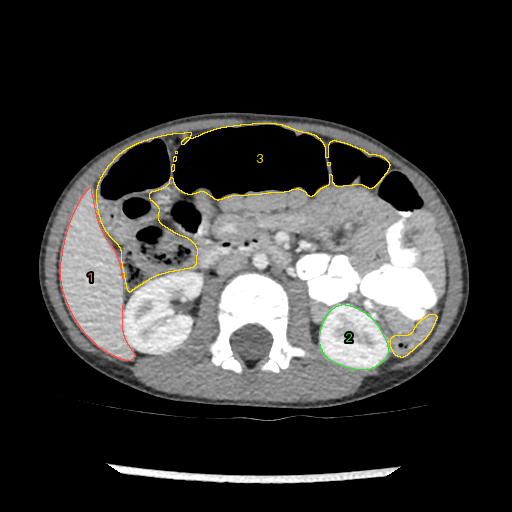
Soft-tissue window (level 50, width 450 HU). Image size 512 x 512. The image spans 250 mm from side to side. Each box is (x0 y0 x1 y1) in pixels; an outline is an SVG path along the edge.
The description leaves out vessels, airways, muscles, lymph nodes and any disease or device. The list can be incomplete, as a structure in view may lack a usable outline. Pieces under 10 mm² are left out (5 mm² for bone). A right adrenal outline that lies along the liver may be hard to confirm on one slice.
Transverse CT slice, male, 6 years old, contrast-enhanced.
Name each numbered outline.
1: liver
2: left kidney
3: large intestine
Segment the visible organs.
| Organ or tissue | Where |
|---|---|
| Liver | outline M89 187L99 225L120 263L123 278L122 330L135 355L131 360L120 359L98 347L74 319L62 291L60 261L66 231L80 198Z |
| Duodenum | outline M256 232H263L267 234L275 244L290 254L292 258L284 267H276L272 263L268 254L259 249L248 255L238 253L225 254L209 268H204L199 265L198 256L206 246L224 239L237 240Z |
| Small intestine | outline M393 169H400L407 175L433 217L445 264V289L438 309L424 315L404 333L391 330L373 311L355 302L336 303L319 324L313 322L307 286L295 268L299 257L314 253L319 248L320 243L312 237L275 229H257L227 238L194 236L179 230L169 216L173 202L199 194L216 204L233 197L294 191L313 198L326 188L361 187L372 191Z |
| Large intestine | outline M252 123L282 124L314 134L323 142L326 157L329 142L336 140L369 154L380 155L390 165L372 188L361 184L336 186L330 174L329 184L312 196L297 188L284 192L232 195L217 200L203 191L184 193L175 186L171 177L165 187L152 191L149 197L159 208V221L195 244L196 264L156 275L129 292L120 248L105 231L97 209L96 189L107 166L123 150L149 138L184 132H191L192 138L216 128Z; outline M428 314H435L437 318L431 331L426 338L407 355L403 357L395 355L390 347V338L394 335L409 334L416 324Z |
| Right kidney | outline M181 272H193L202 278V286L194 299L182 301L175 297L171 300L175 314H186L192 319L188 335L180 345L166 353L152 354L137 350L128 341L124 330V312L129 299L146 283L161 276Z |
| Left kidney | outline M341 304L350 305L365 312L383 333L388 353L385 359L375 367L352 369L331 361L322 352L319 344L322 322L332 308Z |
| Skeleton | outline M244 274H258L271 279L281 286L287 297L286 340L293 348L303 350L304 354L293 355L288 366L277 372L262 368L270 359L273 337L268 329L257 322L246 323L229 336L232 356L239 363L241 371L225 369L212 361L211 347L220 333L218 316L221 311V295L227 285Z |
| Outer skin contour | outline M201 115H242L267 120L309 118L336 123L377 141L433 183L449 205L461 234L467 259L468 292L455 331L430 363L402 383L352 403L317 409H274L190 403L156 397L102 373L68 345L48 311L39 279L42 238L58 198L78 171L102 152L168 122Z |